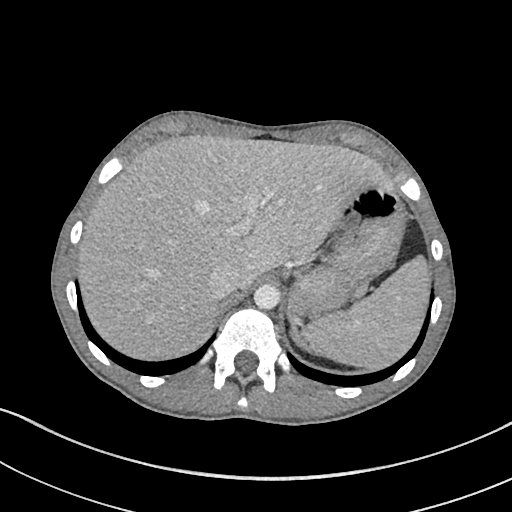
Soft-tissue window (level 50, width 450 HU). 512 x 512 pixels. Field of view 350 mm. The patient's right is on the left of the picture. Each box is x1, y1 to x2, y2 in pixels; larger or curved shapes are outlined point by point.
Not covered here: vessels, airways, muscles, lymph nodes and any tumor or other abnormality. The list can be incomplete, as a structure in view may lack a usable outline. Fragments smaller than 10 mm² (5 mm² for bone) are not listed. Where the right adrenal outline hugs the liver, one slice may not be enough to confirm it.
Axial CT image, boy aged 16, contrast given.
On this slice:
[{"structure": "liver", "location": ["outline [196, 135, 348, 148, 379, 163, 391, 177, 397, 191, 380, 185, 367, 185, 355, 192, 311, 253, 287, 259, 245, 287, 224, 295, 215, 306, 211, 332, 193, 350, 162, 359, 133, 357, 110, 344, 86, 311, 78, 276, 82, 233, 104, 188, 141, 152, 164, 140]"], "area": "199.5 cm²"},
{"structure": "right lung", "location": ["outline [80, 306, 82, 307, 95, 333, 110, 348, 133, 360, 139, 360, 141, 362, 166, 362, 168, 360, 175, 360, 177, 358, 192, 354, 204, 345, 206, 345, 206, 349, 194, 363, 172, 373, 163, 373, 161, 375, 144, 375, 131, 371, 111, 359, 87, 335, 80, 317]"], "area": "7.4 cm²"},
{"structure": "spinal canal", "location": ["x1=234 y1=350 x2=258 y2=373"]},
{"structure": "left adrenal gland", "location": ["outline [286, 307, 290, 313, 303, 320, 302, 325, 298, 326, 296, 331, 298, 340, 305, 352, 293, 341, 289, 334, 288, 330, 290, 323, 286, 315]"], "area": "1.6 cm²"},
{"structure": "stomach", "location": ["outline [368, 186, 393, 192, 405, 205, 405, 231, 393, 263, 384, 272, 357, 286, 338, 308, 309, 318, 294, 314, 287, 304, 293, 274, 325, 249, 332, 228, 347, 203]"], "area": "40.5 cm²"},
{"structure": "left lung", "location": ["outline [424, 327, 424, 334, 419, 348, 410, 359, 407, 360, 396, 371, 383, 379, 372, 383, 366, 383, 364, 385, 334, 385, 331, 383, 324, 383, 322, 381, 312, 379, 302, 374, 290, 360, 290, 357, 293, 357, 298, 362, 309, 368, 337, 376, 360, 376, 363, 374, 371, 374, 388, 368, 402, 359, 414, 345]"], "area": "6.3 cm²"},
{"structure": "spleen", "location": ["outline [415, 256, 421, 256, 427, 264, 427, 298, 417, 334, 400, 357, 381, 367, 366, 368, 317, 355, 307, 347, 303, 329, 310, 322, 351, 307, 374, 292]"], "area": "37.1 cm²"},
{"structure": "bones", "location": ["x1=66 y1=282 x2=76 y2=309", "x1=70 y1=221 x2=81 y2=243", "x1=88 y1=342 x2=109 y2=365", "outline [114, 158, 117, 159, 121, 165, 121, 168, 107, 181, 103, 183, 100, 182, 99, 176, 103, 167]", "x1=140 y1=376 x2=164 y2=387", "x1=203 y1=350 x2=211 y2=361", "outline [247, 309, 253, 309, 269, 318, 280, 348, 279, 353, 284, 354, 288, 362, 288, 368, 284, 369, 278, 360, 275, 360, 273, 368, 275, 385, 271, 392, 263, 386, 264, 381, 257, 374, 259, 365, 257, 354, 247, 348, 242, 349, 234, 356, 234, 371, 225, 378, 223, 385, 219, 389, 214, 386, 217, 359, 214, 342, 230, 317, 236, 312]", "x1=238 y1=398 x2=247 y2=406", "x1=335 y1=388 x2=361 y2=398", "outline [413, 359, 415, 360, 415, 362, 411, 370, 402, 378, 394, 381, 393, 378, 398, 370]", "x1=401 y1=178 x2=419 y2=199", "x1=431 y1=240 x2=442 y2=259", "x1=431 y1=298 x2=441 y2=323"]},
{"structure": "skin surface", "location": ["outline [176, 110, 202, 112, 264, 126, 324, 120, 356, 122, 387, 139, 409, 162, 425, 186, 449, 244, 455, 283, 453, 312, 445, 336, 430, 364, 410, 386, 375, 407, 321, 423, 284, 425, 241, 417, 189, 419, 160, 413, 136, 403, 96, 376, 83, 363, 68, 339, 52, 296, 52, 263, 60, 232, 92, 174, 107, 154, 146, 120]"]}]